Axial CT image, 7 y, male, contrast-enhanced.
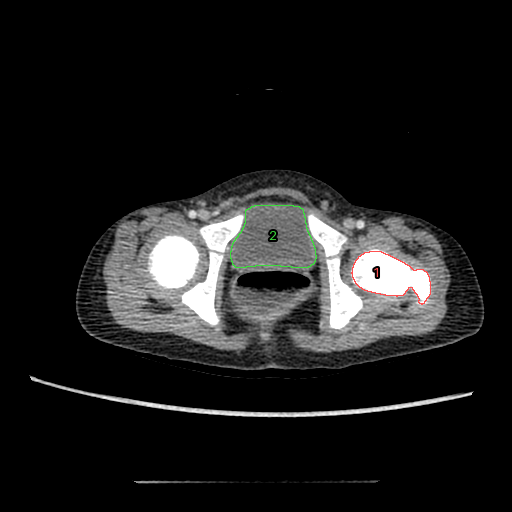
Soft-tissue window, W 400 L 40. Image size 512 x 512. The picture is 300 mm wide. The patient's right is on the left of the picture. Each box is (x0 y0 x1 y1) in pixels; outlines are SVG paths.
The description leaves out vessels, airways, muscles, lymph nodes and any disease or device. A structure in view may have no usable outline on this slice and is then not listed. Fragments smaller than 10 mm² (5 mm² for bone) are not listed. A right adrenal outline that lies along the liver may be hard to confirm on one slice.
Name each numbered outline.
1: upper left femur
2: bladder
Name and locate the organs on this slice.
Head of the right femur: (148 235 199 288)
Bladder: outline M254 205H293L302 208L306 227L315 248L314 263L308 267H235L230 258L231 246L244 225L245 210Z
Rectum: outline M256 268L304 270L315 283V294L269 326L260 327L249 323L235 311L230 297V286L240 272Z
Upper left femur: outline M369 251H381L404 262L414 270L423 269L426 271L430 281V294L424 303L418 302L419 299L411 287L403 295L397 296L375 293L359 287L352 277V267L358 256Z
Remaining bones: outline M210 252H214L222 256L217 273L213 302L214 311L218 320L215 324H211L201 318L182 301V295L185 292L206 280L209 269Z; outline M237 215H241L243 217L240 228L237 233L227 242L225 249L221 252L209 248L200 230L206 226L223 222Z; outline M310 215L314 216L345 238L337 253L328 256L325 254L323 246L312 235L309 228L308 217Z; outline M334 258L339 259L340 279L362 301L361 308L349 319L343 327L340 328L331 327L329 322L331 306L329 270L326 261Z
Body surface (skin): outline M276 169L307 174L354 204L415 216L449 234L465 252L479 284L483 317L478 329L450 345L341 369L238 371L131 351L100 341L83 328L76 309L78 281L93 246L116 221L144 206L187 198L242 174Z